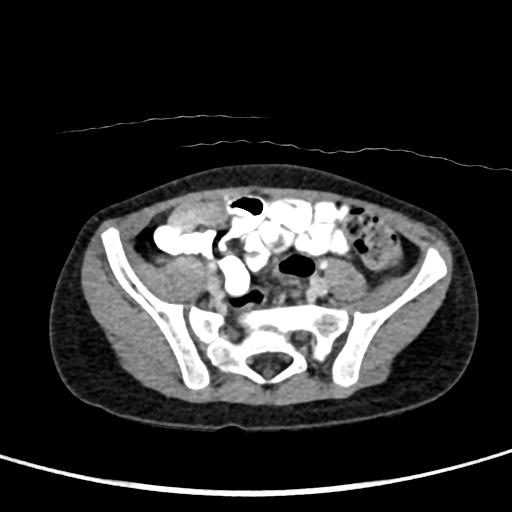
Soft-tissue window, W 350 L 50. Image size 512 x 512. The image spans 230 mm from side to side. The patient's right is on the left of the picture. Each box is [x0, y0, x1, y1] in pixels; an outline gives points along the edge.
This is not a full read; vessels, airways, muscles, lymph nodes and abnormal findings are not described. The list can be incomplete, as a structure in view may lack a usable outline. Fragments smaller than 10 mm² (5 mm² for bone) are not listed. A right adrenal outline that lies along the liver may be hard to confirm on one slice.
Transverse CT slice, girl, 4 years old, with contrast.
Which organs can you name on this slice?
Small bowel and large bowel.
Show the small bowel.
Outline 239,194 334,200 347,204 338,224 351,252 340,256 315,256 301,250 290,250 266,268 245,291 232,294 224,287 219,266 212,259 198,254 171,254 155,246 155,229 176,206 194,200 214,200.
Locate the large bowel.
Outline 253,286 259,286 263,288 266,292 266,299 262,306 252,306 239,310 234,310 228,306 226,303 226,298 228,296 241,296 245,294; outline 292,252 299,252 305,254 312,257 316,261 317,268 311,277 297,279 292,277 275,277 273,275 273,269 275,264; outline 353,205 361,206 370,211 400,236 405,254 405,260 401,266 389,270 373,271 363,265 341,225 344,216.
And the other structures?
Bone: outline 110,228 117,230 125,258 144,287 159,300 182,306 182,317 188,335 207,371 208,382 205,386 194,389 186,384 174,351 164,333 150,314 118,281 108,260 102,239 102,234; outline 310,304 345,311 345,329 334,338 329,351 321,359 315,355 318,341 312,331 303,328 287,330 283,334 285,342 303,357 306,366 275,382 272,380 294,361 289,353 266,350 249,355 245,364 264,380 257,382 247,375 214,364 208,356 210,344 196,334 189,318 193,306 219,314 223,321 217,328 218,336 233,346 240,346 254,330 244,321 248,314; outline 430,248 434,249 443,260 446,267 445,274 403,303 379,325 363,353 357,379 347,386 336,383 333,377 334,363 346,344 354,322 354,314 356,312 362,314 377,312 399,298 414,282
Body surface (skin): outline 256,162 301,164 339,174 416,205 438,217 453,231 473,273 478,324 469,362 458,380 442,396 406,413 352,425 302,431 190,431 120,419 81,400 65,385 52,357 49,314 61,269 88,220 116,202 187,174 217,166